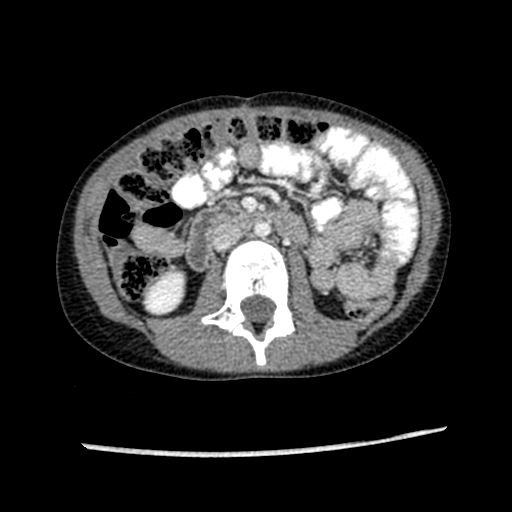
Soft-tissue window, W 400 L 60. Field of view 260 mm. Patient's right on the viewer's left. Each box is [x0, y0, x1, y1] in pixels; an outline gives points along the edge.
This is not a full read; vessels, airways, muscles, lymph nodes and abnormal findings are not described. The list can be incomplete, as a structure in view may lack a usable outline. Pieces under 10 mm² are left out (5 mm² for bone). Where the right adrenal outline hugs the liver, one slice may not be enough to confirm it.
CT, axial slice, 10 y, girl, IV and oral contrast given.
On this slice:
The duodenum is at outline 225,200 234,200 247,213 293,212 304,222 307,236 302,242 294,242 288,237 280,235 269,221 261,219 257,220 247,232 233,223 225,222 220,224 211,234 210,251 205,267 199,271 195,270 186,259 186,243 192,221 203,209. Small intestine at [132, 224, 184, 257]; outline 333,126 351,129 386,146 402,165 415,190 419,214 417,240 411,257 395,272 392,290 356,299 343,295 335,284 327,290 320,290 311,282 306,250 316,234 311,214 313,205 331,195 346,201 360,198 363,194 362,189 349,187 347,174 333,165 299,183 238,164 234,175 221,190 191,209 181,206 171,196 177,180 202,165 222,147 262,142 307,147. Large intestine: outline 242,114 275,114 323,121 329,125 307,144 281,140 223,143 200,164 176,179 169,189 169,197 183,211 181,222 171,229 140,222 130,231 130,239 137,250 166,258 171,264 148,284 139,299 125,300 116,286 97,232 97,215 108,188 140,150 162,136 208,120; outline 391,292 395,294 395,298 391,305 384,313 372,321 355,321 349,318 343,310 342,305 346,301 360,302 380,298. Right kidney at [143, 272, 185, 315]. Bones at outline 251,241 270,245 280,256 287,275 286,304 293,325 291,333 275,337 267,344 263,352 265,363 262,365 256,362 253,346 245,337 235,335 229,329 214,323 202,322 202,318 217,312 225,303 224,273 230,255 236,248 with a hole 255,292 269,297 276,304 274,324 266,331 261,342 241,325 244,317 239,307 240,302. Skin surface: outline 273,91 313,94 363,110 411,137 435,165 449,201 451,234 441,285 423,320 402,342 367,363 337,373 306,378 183,379 136,369 96,350 68,321 56,282 60,221 68,196 81,173 122,135 172,106 206,96 253,95.